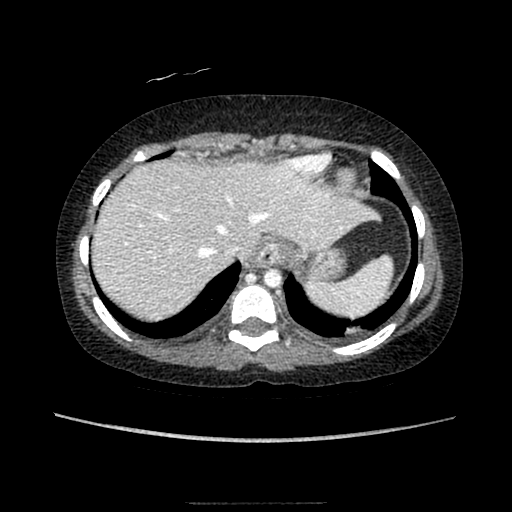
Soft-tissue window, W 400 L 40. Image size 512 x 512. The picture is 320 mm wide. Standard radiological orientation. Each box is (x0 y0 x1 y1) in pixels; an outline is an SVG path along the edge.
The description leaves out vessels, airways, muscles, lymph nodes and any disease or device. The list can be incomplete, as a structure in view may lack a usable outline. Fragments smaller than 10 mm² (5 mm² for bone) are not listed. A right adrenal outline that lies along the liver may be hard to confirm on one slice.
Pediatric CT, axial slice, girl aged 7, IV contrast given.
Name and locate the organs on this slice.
Liver: outline M161 160H178L203 167L263 164L363 204L374 210L379 218L356 225L318 251H308L265 229L249 253L216 273L177 313L158 321L141 319L119 307L99 285L92 266V238L102 205L114 187L136 168Z; 103.7 cm². Right lung at outline M236 263L240 267L237 281L218 311L181 335L149 337L133 331L122 324L110 312L104 302L105 298L127 316L139 322L147 324L161 322L184 310L211 280Z; 11.3 cm². Spinal canal at (241 318 266 335). Esophagus: (257 244 280 264); 1.5 cm². The heart is at (281 152 358 189); 7.5 cm². The left lung is at outline M289 276H291L300 286L305 298L311 305L331 317L349 321L340 335H321L302 325L293 318L286 303V294L284 291V282Z; outline M370 163L376 164L386 172L399 188L413 217L417 241L415 270L409 292L391 315L371 329L354 322L382 306L393 295L408 270L413 250L410 227L402 210L390 199L371 191L372 177Z; 15.1 cm². The spleen is at outline M384 254H388L392 259L391 280L379 302L360 315L341 316L328 313L316 306L304 290L306 282L331 283L344 280L370 261Z; 12.4 cm². Stomach at (304 248 347 281); 4.4 cm². Bones at (79 237 88 263); (93 180 109 205); outline M96 297L100 300L113 320L129 339H125L117 334L102 320L94 307L93 299Z; (134 151 145 160); outline M232 330H237L243 336L246 335L250 337H259L267 331L275 330L278 337L276 340L266 343L253 351L246 346L230 339L228 335Z; (232 285 275 323); outline M391 324L394 327L390 334L377 345L365 351L354 354H340L335 351L338 348H342L365 340Z; outline M374 151L383 154L395 166L399 174L398 177H395L390 174L372 158V152Z; outline M419 264L423 266L424 278L419 292L415 298L412 301H410L412 285L416 269Z; (412 206 424 236). The skin surface is at outline M222 94H299L349 102L397 126L429 158L447 188L457 217L462 247V284L449 330L425 359L393 375L327 387L256 383L243 387L205 388L139 377L98 360L80 345L67 322L56 273L58 222L75 179L94 152L134 118L173 102Z.